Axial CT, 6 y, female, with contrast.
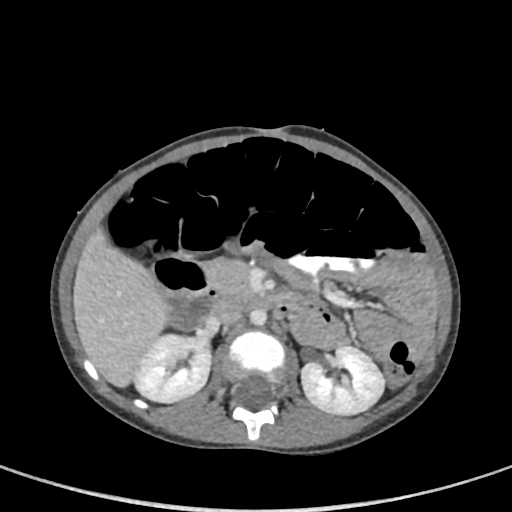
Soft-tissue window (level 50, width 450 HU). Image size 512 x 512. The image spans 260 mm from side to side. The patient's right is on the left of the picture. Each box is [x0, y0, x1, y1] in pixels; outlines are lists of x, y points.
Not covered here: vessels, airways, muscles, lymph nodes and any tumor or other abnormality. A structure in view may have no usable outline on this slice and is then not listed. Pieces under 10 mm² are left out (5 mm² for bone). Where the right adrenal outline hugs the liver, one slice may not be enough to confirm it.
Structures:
The liver is at outline 98,228 113,250 145,269 163,310 162,329 140,357 129,384 124,387 113,384 96,369 76,325 76,272 84,249; 24.0 cm². Large intestine at outline 258,134 274,135 325,150 369,172 387,185 411,214 421,234 419,240 404,249 378,250 352,231 320,229 302,212 256,211 255,204 249,208 249,216 239,232 212,252 137,257 119,251 106,239 103,219 107,210 140,175 173,158; [382, 339, 416, 389]; 65.7 cm². The right kidney is at outline 164,334 206,340 211,352 210,369 205,384 191,395 170,403 156,402 144,397 136,389 133,381 141,359 151,345; 10.8 cm². Duodenum at outline 163,256 186,257 194,260 210,278 213,286 225,296 225,299 204,323 196,329 180,330 168,323 162,298 150,275 154,261; [244, 298, 290, 312]; 10.9 cm². The pancreas is at [202, 258, 253, 296]; 3.6 cm². Small intestine at outline 257,212 303,214 318,230 349,232 376,252 402,252 423,242 429,251 435,275 437,318 433,338 422,359 415,355 409,339 397,337 377,360 358,336 352,313 356,309 369,309 395,318 398,316 373,290 339,279 323,279 318,286 318,296 342,321 350,342 327,350 299,344 290,329 296,315 290,301 293,294 290,284 258,258 225,248; 42.7 cm². Spinal canal at [236, 375, 272, 408]. The left kidney is at outline 342,346 352,346 365,353 379,368 384,379 383,391 376,402 361,412 349,415 331,413 316,406 304,393 301,379 302,368 308,363 319,364 327,378 335,377 339,381 343,374 348,374 349,372 338,364 335,357 335,350; 10.0 cm². The bones are at [85, 362, 96, 377]; [136, 400, 145, 407]; [230, 332, 283, 371]; outline 272,407 275,408 275,413 273,415 272,422 264,423 259,428 259,434 255,439 251,439 249,437 246,425 241,420 234,417 234,411 237,408 243,408 249,412 256,413. The skin surface is at outline 291,126 316,128 351,145 406,188 440,229 455,264 460,299 457,336 447,367 428,397 405,418 358,445 332,453 297,456 254,449 197,449 149,435 114,416 92,399 74,378 60,351 52,324 50,285 64,236 84,204 112,176 173,142 219,128 238,128 263,134.